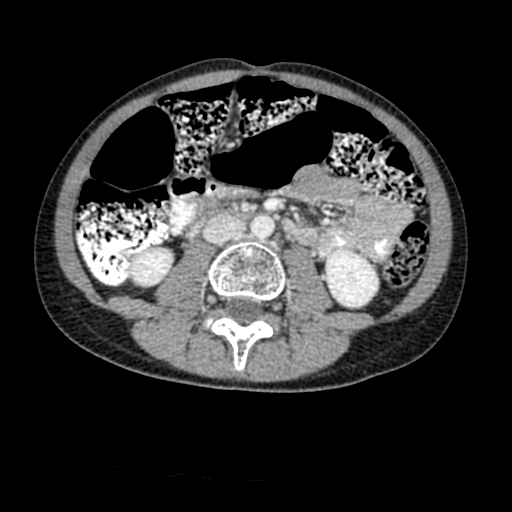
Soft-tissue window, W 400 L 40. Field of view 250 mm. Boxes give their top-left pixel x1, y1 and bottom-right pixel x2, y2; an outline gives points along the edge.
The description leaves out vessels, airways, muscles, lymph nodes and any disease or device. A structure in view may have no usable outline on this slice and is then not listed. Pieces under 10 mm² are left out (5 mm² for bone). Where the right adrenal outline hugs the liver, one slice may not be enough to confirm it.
Axial CT, girl, 7 years old, with intravenous and oral contrast.
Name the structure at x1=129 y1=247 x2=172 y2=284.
Right kidney.
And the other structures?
- Duodenum: x1=204 y1=201 x2=239 y2=224
- Small intestine: outline [211, 180, 237, 188, 257, 190, 259, 192, 259, 197, 255, 200, 220, 201, 187, 230, 175, 237, 173, 236, 170, 230, 170, 207, 172, 199, 190, 195, 202, 197, 206, 193]; outline [311, 166, 321, 167, 337, 178, 351, 180, 371, 195, 409, 209, 410, 214, 398, 228, 386, 261, 374, 261, 351, 246, 342, 246, 329, 255, 318, 256, 308, 244, 295, 237, 287, 218, 288, 192, 297, 174]; about 23.2 cm² on this slice
- Large intestine: outline [241, 76, 280, 80, 351, 102, 380, 119, 398, 138, 421, 176, 429, 210, 427, 253, 420, 270, 407, 287, 399, 289, 391, 285, 386, 271, 398, 237, 414, 217, 413, 209, 406, 203, 376, 195, 360, 180, 339, 176, 321, 163, 302, 166, 289, 183, 273, 188, 237, 185, 210, 174, 202, 193, 192, 191, 169, 197, 167, 242, 135, 251, 129, 259, 129, 276, 125, 281, 108, 286, 89, 270, 75, 244, 73, 214, 91, 163, 107, 137, 157, 98]; about 88.6 cm² on this slice
- Left kidney: x1=325 y1=250 x2=377 y2=305; about 5.3 cm² on this slice
- Skeleton: outline [224, 317, 234, 321, 242, 328, 246, 328, 257, 321, 263, 321, 272, 329, 272, 334, 270, 336, 259, 337, 248, 348, 245, 363, 240, 370, 236, 369, 234, 364, 234, 348, 230, 341, 225, 335, 217, 334, 214, 332, 210, 324, 209, 326, 207, 325, 208, 320, 211, 320, 213, 323, 216, 320]; outline [241, 244, 260, 246, 273, 258, 280, 276, 284, 279, 285, 291, 282, 294, 270, 299, 258, 299, 250, 295, 223, 295, 214, 289, 209, 271, 216, 257, 222, 251]
- Outer skin contour: outline [214, 58, 228, 58, 260, 67, 299, 62, 339, 73, 394, 104, 436, 148, 455, 182, 463, 206, 467, 265, 463, 290, 451, 322, 439, 340, 418, 359, 365, 381, 328, 390, 267, 393, 214, 389, 157, 379, 114, 365, 74, 343, 52, 321, 36, 284, 34, 236, 42, 199, 61, 159, 84, 128, 129, 91, 182, 66]